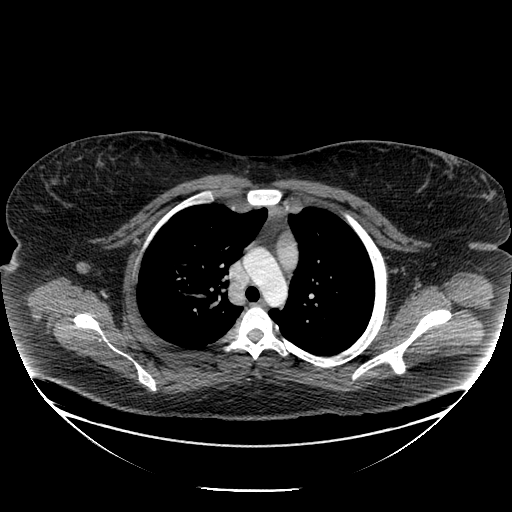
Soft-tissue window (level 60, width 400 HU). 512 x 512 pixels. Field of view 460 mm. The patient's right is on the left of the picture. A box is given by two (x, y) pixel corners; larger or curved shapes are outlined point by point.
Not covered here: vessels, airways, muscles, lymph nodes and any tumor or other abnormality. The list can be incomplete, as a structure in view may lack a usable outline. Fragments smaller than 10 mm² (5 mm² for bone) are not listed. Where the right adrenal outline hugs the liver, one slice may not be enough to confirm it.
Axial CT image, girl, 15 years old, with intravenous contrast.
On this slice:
The spinal canal is at (248, 329)-(263, 340). Right lung at outline (203, 204) (220, 204) (237, 214) (263, 208) (267, 214) (255, 237) (228, 266) (221, 279) (225, 286) (219, 289) (216, 299) (209, 305) (211, 309) (217, 306) (224, 295) (232, 305) (241, 309) (239, 315) (216, 340) (200, 347) (183, 347) (166, 340) (149, 327) (139, 309) (137, 286) (143, 258) (159, 230) (181, 210) with a hole (192, 293) (204, 293) (206, 297) (196, 298). Left lung: outline (305, 208) (325, 210) (347, 224) (364, 247) (372, 269) (374, 299) (366, 326) (353, 343) (337, 353) (319, 355) (299, 347) (283, 335) (270, 315) (272, 310) (282, 311) (289, 298) (289, 287) (301, 256) (289, 217) with a hole (311, 291) (315, 295) (313, 300) (308, 299). The right breast is at outline (130, 131) (157, 132) (218, 150) (231, 159) (235, 170) (204, 174) (172, 185) (104, 234) (46, 244) (20, 244) (14, 240) (6, 221) (7, 201) (16, 183) (35, 161) (74, 140). The left breast is at outline (353, 140) (427, 146) (449, 152) (480, 167) (498, 182) (504, 194) (510, 222) (507, 239) (489, 247) (452, 245) (428, 239) (406, 229) (360, 195) (314, 177) (298, 164) (299, 158) (309, 150). Skeleton at outline (83, 313) (90, 315) (98, 323) (102, 333) (114, 348) (131, 357) (153, 379) (155, 382) (154, 390) (139, 379) (138, 370) (136, 366) (126, 356) (115, 351) (109, 346) (98, 331) (91, 328) (79, 328) (74, 326) (76, 325) (74, 322) (74, 318) (78, 314); outline (207, 191) (211, 194) (211, 201) (204, 203) (192, 203) (175, 211) (160, 225) (145, 245) (150, 233) (155, 226) (173, 208) (189, 198); outline (347, 216) (351, 217) (371, 239) (382, 257) (386, 273) (384, 315) (380, 328) (370, 343) (347, 361) (330, 366) (317, 365) (287, 349) (286, 354) (283, 355) (284, 352) (280, 347) (279, 352) (271, 347) (265, 348) (255, 359) (245, 349) (227, 349) (237, 338) (244, 315) (255, 307) (263, 310) (270, 319) (272, 333) (277, 340) (282, 343) (286, 340) (319, 358) (331, 359) (337, 356) (349, 349) (362, 336) (375, 306) (375, 270) (364, 242) with a hole (255, 327) (260, 329) (264, 335) (254, 344) (246, 335); (248, 190)-(280, 205); outline (439, 309) (447, 310) (451, 314) (450, 318) (445, 323) (433, 326) (423, 332) (405, 349) (401, 356) (405, 366) (403, 372) (397, 373) (387, 361) (383, 361) (369, 368) (367, 371) (363, 372) (356, 378) (353, 378) (353, 374) (361, 366) (406, 340) (413, 332) (420, 320) (427, 313). Outer skin contour at outline (134, 130) (160, 132) (235, 154) (259, 156) (295, 154) (349, 140) (386, 140) (449, 151) (485, 170) (498, 182) (504, 195) (511, 225) (505, 244) (511, 253) (511, 272) (510, 293) (500, 332) (492, 355) (478, 378) (435, 421) (364, 438) (309, 446) (225, 448) (189, 445) (139, 437) (67, 418) (30, 376) (11, 330) (2, 296) (0, 264) (11, 256) (15, 242) (5, 220) (5, 208) (21, 176) (50, 151) (82, 138).